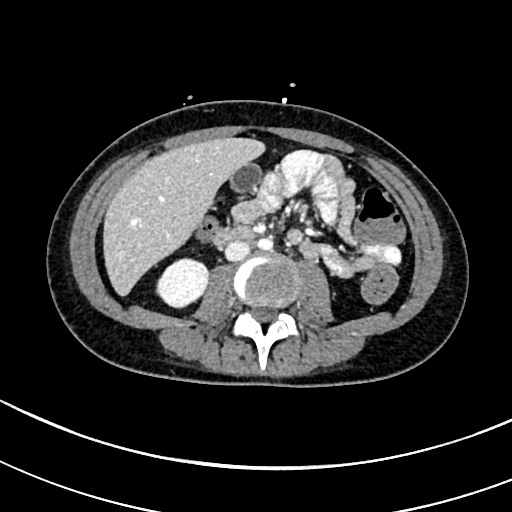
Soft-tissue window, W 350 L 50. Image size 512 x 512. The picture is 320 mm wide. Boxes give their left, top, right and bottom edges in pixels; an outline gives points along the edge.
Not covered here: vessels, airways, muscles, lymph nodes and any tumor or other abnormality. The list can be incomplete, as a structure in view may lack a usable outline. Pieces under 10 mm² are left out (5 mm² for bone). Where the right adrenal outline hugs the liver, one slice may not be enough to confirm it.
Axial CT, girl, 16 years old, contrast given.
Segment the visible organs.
Liver at outline (230, 137) (258, 140) (265, 148) (228, 174) (183, 243) (146, 270) (125, 295) (120, 295) (110, 281) (103, 253) (104, 219) (112, 198) (153, 157) (191, 144). Right kidney: outline (182, 258) (190, 258) (202, 263) (207, 269) (208, 280) (205, 289) (199, 297) (186, 305) (176, 307) (166, 303) (156, 293) (156, 285) (163, 271) (170, 264). Large bowel: outline (208, 215) (212, 215) (217, 219) (218, 228) (211, 241) (206, 244) (198, 241) (194, 232) (203, 218); left=212, top=196, right=225, bottom=211; outline (370, 185) (381, 188) (401, 215) (406, 229) (405, 239) (401, 243) (362, 243) (354, 237) (354, 219) (362, 193); outline (376, 264) (386, 264) (392, 266) (399, 276) (399, 282) (396, 289) (388, 300) (381, 305) (374, 305) (368, 303) (363, 299) (360, 292) (364, 278) (371, 268). The duodenum is at outline (237, 225) (245, 225) (251, 228) (255, 235) (254, 240) (252, 242) (234, 240) (222, 245) (214, 244) (214, 238) (221, 228) (226, 227) (231, 229). Gallbladder: outline (247, 163) (253, 163) (259, 167) (261, 170) (261, 178) (249, 190) (244, 192) (237, 191) (233, 189) (230, 184) (230, 176) (235, 169). Small bowel: outline (298, 149) (330, 154) (340, 160) (344, 173) (355, 180) (355, 209) (350, 227) (354, 239) (359, 244) (397, 246) (402, 256) (398, 265) (376, 262) (344, 279) (333, 275) (320, 257) (303, 256) (286, 239) (288, 229) (297, 228) (316, 243) (328, 243) (344, 260) (353, 261) (360, 255) (333, 227) (324, 223) (308, 186) (287, 198) (275, 212) (261, 215) (249, 223) (233, 221) (232, 206) (254, 198) (265, 173) (285, 155). Bone at outline (258, 257) (265, 258) (266, 261) (255, 265) (252, 268) (245, 281) (244, 297) (241, 297) (234, 287) (236, 276) (241, 268) (247, 264) (252, 258); outline (246, 313) (248, 313) (259, 324) (261, 333) (264, 336) (268, 332) (270, 326) (278, 320) (278, 316) (280, 314) (287, 314) (294, 320) (296, 333) (291, 333) (285, 337) (281, 337) (271, 344) (267, 353) (265, 367) (263, 369) (260, 367) (258, 349) (255, 341) (250, 336) (240, 333) (236, 334) (234, 330) (236, 321) (239, 316). Body surface (skin) at outline (214, 100) (284, 102) (336, 114) (386, 140) (437, 189) (451, 209) (463, 236) (469, 283) (455, 328) (430, 357) (398, 375) (352, 385) (209, 385) (153, 377) (117, 367) (95, 355) (72, 334) (54, 304) (46, 275) (48, 235) (62, 199) (84, 169) (135, 126) (188, 104).